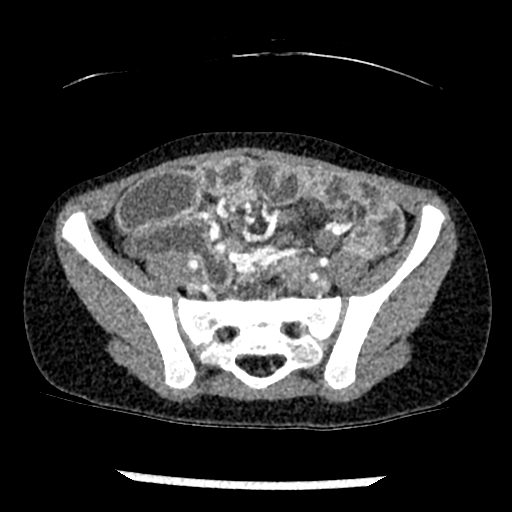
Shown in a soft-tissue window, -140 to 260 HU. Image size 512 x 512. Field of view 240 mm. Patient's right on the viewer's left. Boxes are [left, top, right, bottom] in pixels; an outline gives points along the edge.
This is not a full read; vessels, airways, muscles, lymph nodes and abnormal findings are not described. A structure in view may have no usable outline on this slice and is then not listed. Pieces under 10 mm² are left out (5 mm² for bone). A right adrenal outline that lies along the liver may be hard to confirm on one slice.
Pediatric CT, axial slice, 5-year-old female, with intravenous contrast.
Structures:
Small intestine: outline 230,156 278,161 370,180 400,207 404,217 401,240 393,249 375,258 350,252 339,243 326,251 316,245 314,231 325,228 346,237 354,224 332,218 325,211 317,216 306,213 305,221 292,229 295,236 304,240 305,247 301,253 287,258 279,271 265,281 225,288 208,285 202,263 193,255 170,253 136,257 123,251 124,236 116,225 114,211 121,196 133,184 158,170 190,170 202,162
Large intestine: [282, 256, 314, 289]
Skeleton: outline 77,212 84,214 90,235 105,260 126,281 149,295 171,298 177,331 195,372 192,381 186,387 175,388 165,382 161,352 136,305 121,288 63,237 62,229 65,222; outline 337,297 341,306 334,328 327,337 321,340 314,338 321,348 319,360 293,369 263,388 251,387 230,370 204,363 200,357 213,342 230,344 240,334 237,326 218,327 207,344 195,345 177,315 180,298 273,301 with a hole 293,320 307,325 311,334 297,340 282,334 279,330 281,323 with a hole 241,353 280,353 287,361 271,376 257,378 234,363 235,357; outline 427,205 437,208 444,216 433,245 423,259 391,291 376,312 357,355 354,380 345,387 333,388 328,384 324,373 340,334 349,298 373,293 401,267 414,245 420,228 422,209
Outer skin contour: outline 215,131 274,131 321,138 425,176 456,198 481,244 491,294 491,320 485,352 474,375 457,394 423,413 373,425 333,430 256,429 189,425 105,409 65,393 48,381 38,368 28,344 23,297 32,245 50,207 73,186 162,144 192,134